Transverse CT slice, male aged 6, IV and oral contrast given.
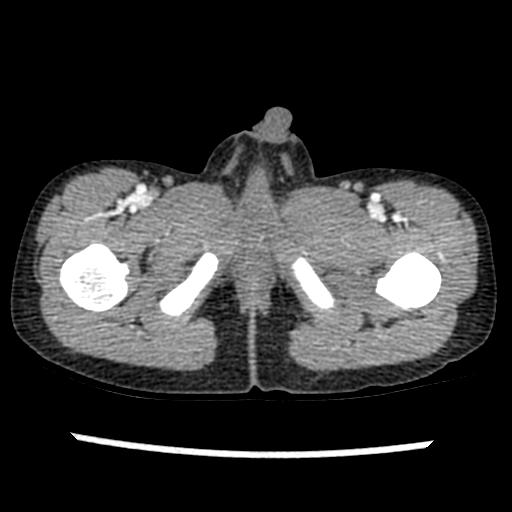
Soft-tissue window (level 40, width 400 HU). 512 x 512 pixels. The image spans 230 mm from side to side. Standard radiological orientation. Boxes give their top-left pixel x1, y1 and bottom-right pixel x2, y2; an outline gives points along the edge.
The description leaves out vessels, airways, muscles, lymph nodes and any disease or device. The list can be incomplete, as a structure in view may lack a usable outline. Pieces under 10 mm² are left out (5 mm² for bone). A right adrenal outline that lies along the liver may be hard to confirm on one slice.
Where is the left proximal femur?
Outline [411, 253, 416, 253, 426, 258, 435, 266, 440, 274, 439, 288, 433, 298, 423, 305, 413, 307, 395, 303, 382, 297, 376, 291, 378, 281, 389, 272, 394, 263]; 5.1 cm².
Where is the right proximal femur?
Outline [94, 244, 101, 244, 107, 248, 120, 264, 127, 266, 128, 270, 125, 274, 128, 286, 126, 294, 113, 306, 104, 310, 88, 309, 77, 303, 68, 294, 61, 281, 64, 263, 73, 255]; 6.7 cm².
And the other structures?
- Other bones: outline [207, 252, 216, 257, 218, 261, 217, 266, 212, 276, 199, 291, 191, 304, 179, 315, 170, 315, 162, 311, 160, 302, 190, 275, 198, 261]; outline [298, 258, 303, 258, 308, 263, 319, 280, 329, 292, 333, 300, 332, 305, 330, 307, 321, 308, 318, 306, 310, 299, 303, 289, 299, 280, 296, 277, 292, 266]
- Skin surface: outline [276, 110, 288, 116, 311, 159, 324, 172, 362, 168, 418, 170, 455, 182, 475, 199, 487, 221, 496, 278, 493, 322, 486, 338, 476, 349, 427, 377, 394, 386, 323, 395, 275, 392, 180, 395, 135, 391, 89, 379, 44, 359, 23, 341, 11, 314, 14, 265, 30, 210, 54, 177, 81, 163, 111, 159, 140, 160, 190, 170, 201, 165, 225, 139]